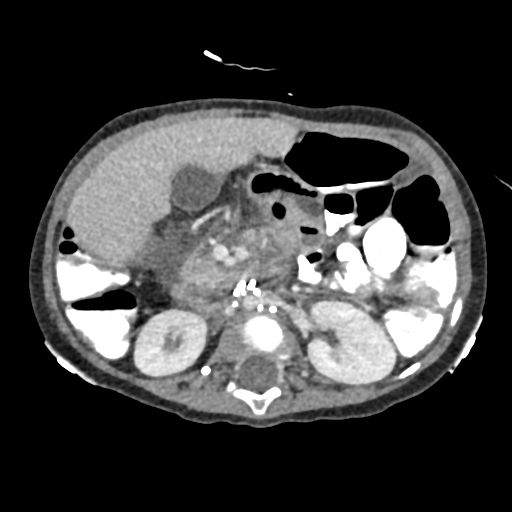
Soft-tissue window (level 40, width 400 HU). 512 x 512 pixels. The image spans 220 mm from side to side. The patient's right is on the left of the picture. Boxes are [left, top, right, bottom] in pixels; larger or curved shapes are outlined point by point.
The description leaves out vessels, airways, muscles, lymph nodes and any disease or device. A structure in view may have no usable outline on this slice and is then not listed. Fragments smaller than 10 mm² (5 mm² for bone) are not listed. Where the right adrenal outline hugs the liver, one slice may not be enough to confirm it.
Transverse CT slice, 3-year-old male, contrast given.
Outlined structures:
[{"structure": "vertebral canal", "location": ["[238, 354, 279, 391]"]},
{"structure": "liver", "location": ["outline 230,117 274,118 293,124 297,130 282,153 272,156 254,154 247,162 230,168 223,175 200,163 183,163 175,167 168,181 168,209 149,226 145,246 130,261 111,261 80,242 68,219 70,204 84,179 112,150 137,136 172,124"], "area": "area 27.3 cm²"},
{"structure": "gallbladder", "location": ["[169, 164, 220, 211]"], "area": "area 3.6 cm²"},
{"structure": "spleen", "location": ["[412, 287, 433, 306]"]},
{"structure": "pancreas", "location": ["[180, 247, 229, 290]"], "area": "area 2.7 cm²"},
{"structure": "duodenum", "location": ["[170, 281, 214, 303]"], "area": "area 1.2 cm²"},
{"structure": "small bowel", "location": ["outline 255,168 282,168 309,188 323,193 349,192 392,182 393,196 388,212 399,224 409,245 422,257 425,285 416,288 408,299 357,297 301,281 296,275 296,266 278,275 265,275 262,264 268,239 259,206 244,190 246,177"], "area": "area 29.0 cm²"},
{"structure": "large bowel", "location": ["outline 65,220 85,249 130,271 127,285 139,300 139,311 129,352 118,360 107,359 93,351 65,315 56,273 57,242", "outline 301,129 341,136 373,137 393,143 420,160 441,187 453,227 457,282 443,325 430,344 410,358 401,356 381,324 379,314 399,301 409,301 428,309 434,304 435,295 425,281 421,253 410,244 400,223 389,211 395,184 390,180 343,191 324,191 309,186 287,170 281,161"], "area": "area 39.8 cm²"},
{"structure": "right kidney", "location": ["outline 170,309 190,312 205,320 203,347 194,362 182,371 165,376 146,375 134,363 136,340 143,326 150,319"], "area": "area 7.1 cm²"},
{"structure": "left kidney", "location": ["outline 321,300 350,304 384,330 396,352 395,363 387,375 369,383 348,383 332,379 313,365 308,355 311,340 320,340 331,346 337,343 335,333 319,327 310,313 310,306"], "area": "area 9.9 cm²"},
{"structure": "bone", "location": ["outline 231,382 234,384 237,390 247,390 255,394 261,395 269,389 276,387 279,389 280,394 266,406 263,413 257,414 244,400 236,397 233,394 233,390 228,390 228,386", "[244, 316, 282, 351]", "[399, 363, 419, 377]", "[451, 299, 461, 325]"]},
{"structure": "body surface (skin)", "location": ["outline 197,98 255,98 307,106 365,105 383,108 411,120 442,147 464,177 476,202 487,262 485,302 479,328 468,352 452,370 420,393 371,415 256,427 185,419 90,383 55,358 44,340 32,307 29,263 40,218 58,178 80,147 113,118 145,106"]}]